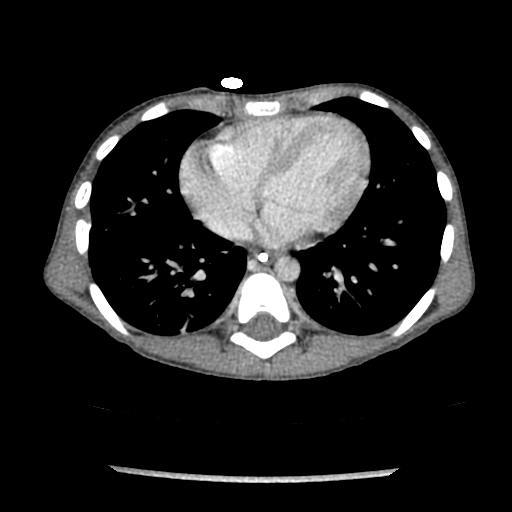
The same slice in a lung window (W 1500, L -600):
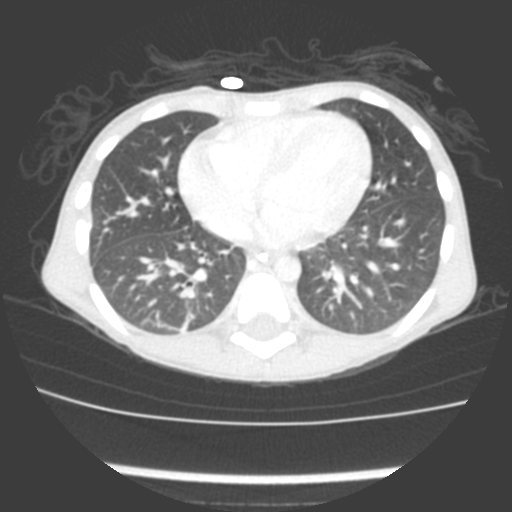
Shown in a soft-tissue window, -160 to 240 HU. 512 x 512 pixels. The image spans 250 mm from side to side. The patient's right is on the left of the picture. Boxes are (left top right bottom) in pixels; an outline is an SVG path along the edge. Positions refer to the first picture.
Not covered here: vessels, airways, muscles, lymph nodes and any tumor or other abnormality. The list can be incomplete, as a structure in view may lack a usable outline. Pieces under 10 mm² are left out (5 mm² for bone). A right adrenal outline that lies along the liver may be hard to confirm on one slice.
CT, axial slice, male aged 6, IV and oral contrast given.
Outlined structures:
Vertebral canal: (248 312 278 341)
Right lung: outline M178 110L206 112L218 118L182 153L177 168V188L193 220L232 247L243 250L245 269L231 298L212 321L190 330L188 325L194 315L189 311L181 326L173 328V333L161 334L146 331L123 318L94 279L90 265V203L100 165L116 145L139 124Z with a hole M128 196L135 200L145 196L149 203H138L136 216L118 214L129 206L125 199Z with a hole M141 257H148L160 273L148 284L137 278L148 272Z with a hole M167 257L182 263L184 272L171 276L164 263Z with a hole M200 267L206 271V279L196 284L193 298H181V284H190L188 277Z
Left lung: outline M338 98H355L385 108L407 127L429 157L445 206L439 262L431 284L401 318L373 333H346L324 325L304 308L296 291L302 271L298 253L315 247L339 231L370 183L372 155L362 128L337 111L319 107Z with a hole M381 237H391L398 244L393 248L382 246L379 243Z with a hole M332 263L343 270L346 286L359 306L345 293L339 302L333 297L335 283L321 275Z
Heart: outline M307 112L332 113L347 119L361 131L369 151V170L363 191L348 217L333 232L304 248L259 247L228 239L195 217L180 189L179 167L185 151L198 136L227 123Z
Esophagus: (254 249 272 264)
Bone: (75 182 90 207); (75 220 90 252); outline M93 285H95L99 289L125 330V333L121 332L114 327L101 313L91 295L90 288Z; (96 136 117 158); (142 103 166 119); outline M285 332L292 333L295 339L291 343L279 349L270 356L264 358L256 355L231 339V337L235 333H242L256 341H269L279 337Z; (238 273 289 322); (246 102 279 115); (360 92 387 106); outline M430 290H433V295L431 301L425 310L406 330L399 335H396V331L408 314L422 297Z; (412 127 430 148); (438 172 452 199); (441 225 453 260)
Body surface (skin): outline M320 84H355L376 90L414 114L437 141L459 190L475 278L469 300L456 313L400 347L342 371L310 379L250 381L188 371L145 357L51 291L44 268L64 200L86 155L115 120L153 98L196 88L273 93Z